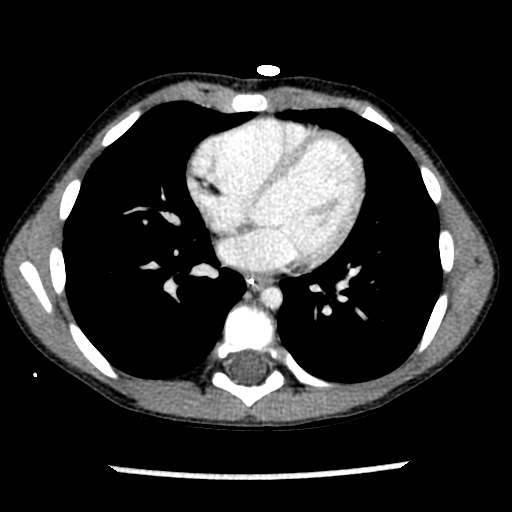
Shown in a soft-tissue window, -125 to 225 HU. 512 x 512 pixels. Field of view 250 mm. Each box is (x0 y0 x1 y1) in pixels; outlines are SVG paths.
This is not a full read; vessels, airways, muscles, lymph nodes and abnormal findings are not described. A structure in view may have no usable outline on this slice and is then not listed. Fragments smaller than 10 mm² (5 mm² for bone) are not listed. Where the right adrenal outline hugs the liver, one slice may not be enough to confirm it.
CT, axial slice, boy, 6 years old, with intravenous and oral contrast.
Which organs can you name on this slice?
Right lung, heart, spinal canal, esophagus and left lung.
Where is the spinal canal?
At (230 351 265 384).
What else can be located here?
- Right lung: outline M171 102H188L220 114L248 112L251 115L236 125L211 130L189 151L183 172L185 187L207 232L216 263L200 261L186 273L176 269L163 281L161 290L180 304L178 289L181 284L175 279L179 274L186 279L192 276L215 280L224 268L238 274L245 288L227 310L217 338L198 363L168 377H142L109 361L76 320L66 292L64 229L92 165L146 113Z with a hole M160 184L166 192V202L159 198Z with a hole M134 204L172 209L182 219V226L176 228L154 212H135L128 216L119 214Z with a hole M150 259L165 267L157 272L134 267Z; about 74.8 cm² on this slice
- Heart: outline M259 116L313 124L336 132L356 148L363 162L364 196L353 226L335 252L308 271L279 274L227 265L216 250L187 186L186 167L201 141Z; about 52.6 cm² on this slice
- Esophagus: (246 274 266 294)
- Left lung: outline M289 110L352 112L386 130L413 159L435 207L441 268L439 292L423 331L409 354L391 370L370 379L338 381L311 373L294 358L278 330V317L284 303L280 283L285 278H299L312 273L340 249L362 215L368 188L364 158L348 135L315 121H299L284 116Z with a hole M349 261L354 265L364 264L345 291L350 299L345 304L333 300V313L327 317L319 315L315 324L311 310L320 299H325L320 294L311 293L307 285L316 281L329 291Z with a hole M354 303L371 317H384L386 320H370L363 331V323L351 312Z; about 58.1 cm² on this slice
- Skeleton: outline M25 262L30 263L37 272L42 287L51 305V307L48 310L42 305L36 293L20 270V266Z; (49 249 65 291); outline M74 181H77L79 183V189L69 213L65 217H62L60 215V204L62 196L66 188Z; outline M72 326L76 327L105 359L114 374L113 376L106 375L84 355L72 336Z; outline M134 112H137L138 115L131 125L112 142L105 144L103 142V139L108 131Z; outline M276 371L280 373L283 378L281 385L263 395L250 405H247L239 397L226 389L217 386L213 382L215 375L217 373H221L236 385L244 387H258L263 385L266 382V380Z; (218 307 271 357); (232 95 266 111); outline M288 355L305 373L321 382L323 385H313L301 381L286 362Z; (362 107 392 130); outline M442 296H444L446 299L445 311L433 337L429 343L424 348L421 349L420 347L423 341L424 332L430 319V316L436 303Z; (422 168 440 201); (439 232 453 270)
- Outer skin contour: outline M174 72H212L256 81L267 80L280 72L322 78L367 90L399 112L442 161L482 221L497 255L499 279L494 299L466 347L436 374L372 411L290 429L253 430L200 427L135 413L106 399L45 357L23 333L1 296V241L75 142L111 102L144 80Z